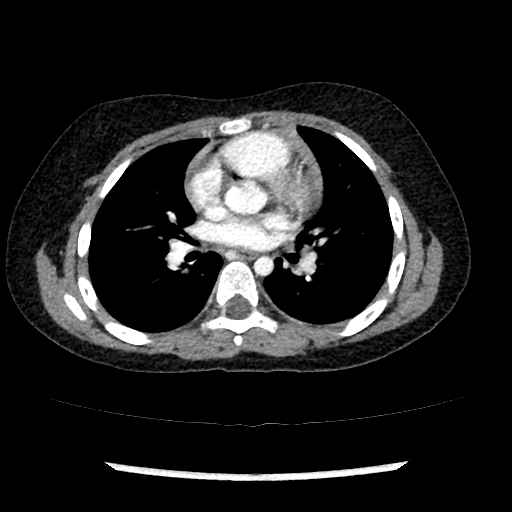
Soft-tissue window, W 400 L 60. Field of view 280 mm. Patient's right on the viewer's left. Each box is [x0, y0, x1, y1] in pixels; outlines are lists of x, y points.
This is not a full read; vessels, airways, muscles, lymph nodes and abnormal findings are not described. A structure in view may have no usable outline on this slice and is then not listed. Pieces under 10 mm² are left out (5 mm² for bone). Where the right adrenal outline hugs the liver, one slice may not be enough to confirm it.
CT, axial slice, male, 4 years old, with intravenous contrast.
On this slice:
| Organ or tissue | Where |
|---|---|
| Spinal canal | [228, 299, 248, 318] |
| Right lung | outline 197,139 204,143 188,161 183,173 183,193 195,216 190,223 180,225 173,210 164,212 177,233 167,240 163,260 174,280 188,274 197,260 210,252 220,256 221,266 203,306 190,319 163,331 137,329 117,319 96,292 89,259 92,227 108,193 137,160 160,146 with a hole 148,223 156,226 136,232 125,231 127,227 |
| Left lung | outline 301,128 318,130 338,140 367,167 383,195 391,223 391,256 375,294 356,313 323,323 305,321 289,314 274,302 264,286 265,278 274,271 278,260 281,268 292,276 313,282 318,267 324,264 318,249 334,240 342,228 340,225 330,233 321,234 326,225 307,227 324,203 326,188 322,167 300,134; [301, 236, 316, 242] |
| Heart | outline 274,128 296,133 313,155 322,182 317,210 295,228 270,238 243,238 212,229 200,219 185,190 184,181 193,158 212,140 |
| Esophagus | [235, 249, 257, 260] |
| Bones | [64, 294, 85, 319]; [77, 224, 90, 256]; [78, 277, 96, 310]; outline 127,160 129,162 121,175 110,189 101,197 99,194 110,174 119,165; outline 109,322 117,323 140,332 145,335 149,341 142,344 132,344 124,341 112,334 106,328 106,324; outline 255,310 275,323 276,327 274,331 270,331 259,326 252,326 245,331 238,333 227,328 210,328 206,325 206,323 220,316 223,316 228,319 245,319 249,317; [216, 262, 257, 306]; [220, 119, 249, 133]; [234, 336, 242, 345]; outline 337,132 348,137 359,145 371,158 374,163 375,169 374,170 370,168 346,145 336,135; outline 382,299 386,300 386,304 374,320 355,333 350,335 340,334 352,319 372,304; outline 390,197 395,199 400,207 400,211 402,214 402,233 401,237 399,238 395,232 390,217 388,204; [388, 252, 404, 293] |
| Skin surface | outline 307,82 346,84 389,100 418,130 453,190 467,231 470,269 454,306 426,334 380,359 335,371 148,373 119,369 75,355 44,336 23,316 10,293 3,268 10,222 32,174 54,142 80,115 103,102 131,96 175,94 233,98 |